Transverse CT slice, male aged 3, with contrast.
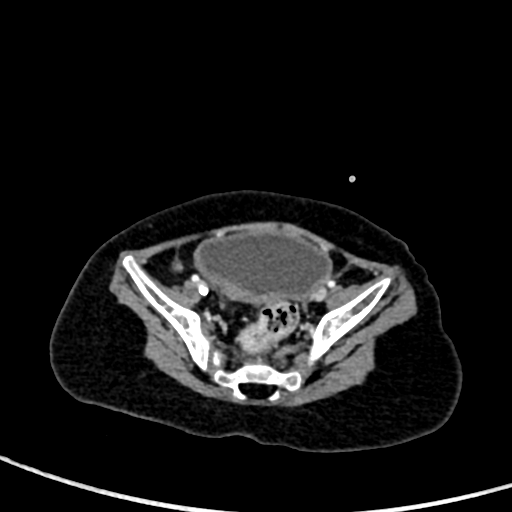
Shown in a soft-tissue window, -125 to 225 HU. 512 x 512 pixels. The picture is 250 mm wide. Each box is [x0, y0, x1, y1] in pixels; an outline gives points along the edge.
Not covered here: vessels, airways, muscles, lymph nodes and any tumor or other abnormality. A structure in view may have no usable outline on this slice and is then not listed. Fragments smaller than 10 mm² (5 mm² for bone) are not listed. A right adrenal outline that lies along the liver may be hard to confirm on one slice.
Anatomy:
Large intestine at [172, 259, 182, 273]; [259, 300, 300, 344]. The urinary bladder is at outline 258,230 294,234 314,245 331,260 328,279 307,299 281,297 251,304 224,294 196,267 194,253 202,242. The rectum is at [235, 323, 271, 357]. The bones are at outline 127,256 131,256 137,267 163,294 178,305 194,312 199,317 201,334 208,343 205,369 193,359 186,343 177,330 141,292 123,263 124,258; [214, 354, 218, 364]; outline 252,365 267,366 280,374 297,373 300,378 299,385 295,389 288,389 281,383 267,383 265,381 254,380 248,380 244,382 241,381 237,384 237,388 243,396 243,398 240,398 234,394 234,390 231,387 220,385 215,379 214,375 219,370 225,375 229,375 233,374 245,366; [271, 394, 277, 399]; outline 386,278 389,279 389,282 373,307 322,354 315,359 310,359 314,344 313,333 321,319 327,313 345,305. Skin surface at outline 236,189 275,191 339,204 379,225 407,246 435,290 443,323 461,364 459,399 443,425 428,435 398,446 346,453 306,453 240,437 191,435 84,403 61,386 50,362 50,337 60,309 91,255 115,234 154,212 205,194.